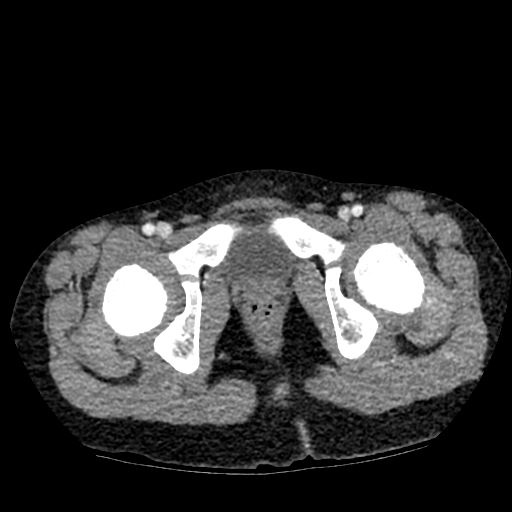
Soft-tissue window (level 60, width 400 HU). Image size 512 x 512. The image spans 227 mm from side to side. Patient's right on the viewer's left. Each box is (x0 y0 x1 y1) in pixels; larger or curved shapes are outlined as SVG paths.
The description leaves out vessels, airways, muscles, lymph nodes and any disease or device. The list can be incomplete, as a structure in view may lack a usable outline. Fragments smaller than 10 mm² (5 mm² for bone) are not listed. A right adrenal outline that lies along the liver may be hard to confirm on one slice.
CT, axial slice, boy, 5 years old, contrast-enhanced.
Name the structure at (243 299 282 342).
Rectum.
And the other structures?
Urinary bladder: outline M256 229L272 230L280 237L293 257L292 270L287 276L274 281L255 283L233 281L222 270L227 252L235 236Z
Prostate: (239 284 281 299)
Right proximal femur: outline M130 264L143 266L160 280L167 293V304L163 318L157 326L137 335L124 336L115 331L104 319L102 300L111 274L116 269Z
Left proximal femur: outline M388 241L404 249L425 282L423 301L419 309L409 316L399 315L368 303L358 291L354 281V267L362 253L373 244Z
Other bones: outline M184 281L198 282L202 298L199 327V364L194 371L187 374L178 371L166 361L154 350L153 345L156 336L176 316L181 314L186 306V294L182 285Z; outline M218 224L229 225L236 229L222 260L214 266L206 263L202 264L198 270L197 277L188 273H179L169 258V254L179 250L209 228Z; outline M286 217L297 218L308 226L342 244L344 247L341 254L337 259L327 264L318 253H314L308 257H300L296 255L272 227L275 220Z; outline M335 267H339L341 270L338 283L342 295L348 299L351 298L368 310L378 323L369 345L356 358L345 357L338 349L325 295L326 271Z
Outer skin contour: outline M256 169L289 170L342 182L424 190L446 197L474 215L510 261L511 268L507 298L510 303L475 385L450 420L432 437L402 449L366 457L303 461L251 469H216L163 463L88 445L70 430L47 402L18 348L12 327V311L29 268L49 244L84 222L217 176Z